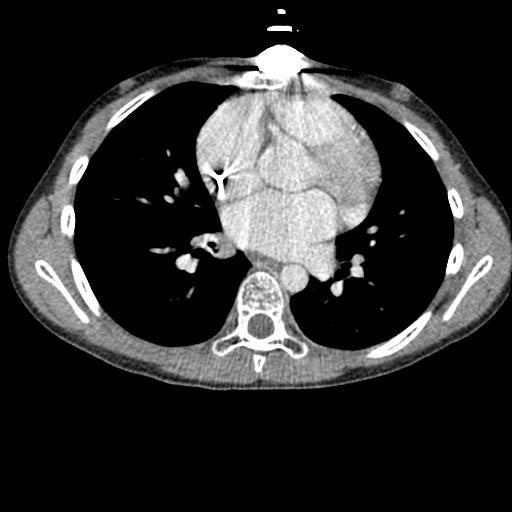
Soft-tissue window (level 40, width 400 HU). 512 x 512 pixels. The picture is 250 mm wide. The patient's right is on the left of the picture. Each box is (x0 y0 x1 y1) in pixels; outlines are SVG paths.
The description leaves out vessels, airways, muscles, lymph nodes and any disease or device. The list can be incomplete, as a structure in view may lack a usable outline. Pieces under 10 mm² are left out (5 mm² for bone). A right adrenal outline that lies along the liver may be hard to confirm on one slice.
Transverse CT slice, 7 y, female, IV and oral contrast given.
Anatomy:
Right lung at outline M185 81L235 88L207 118L196 138L197 168L213 198L221 227L218 231L196 236L192 242L221 259L240 251L249 260L250 267L238 287L225 322L215 335L192 345L162 346L126 331L99 304L75 254L73 202L77 184L91 156L112 128L163 89Z with a hole M178 170L187 178L184 186L174 177Z with a hole M185 253L197 260L196 269L191 273L181 270L175 263Z. Heart: outline M269 91H290L332 100L369 136L379 163V184L365 215L335 244L305 255L287 256L251 247L230 234L218 216L196 158L201 131L212 115L234 100Z. The spinal canal is at outline M257 314L266 315L273 323V331L267 337H254L250 335L248 332V323L250 319Z. The esophagus is at (251 253 278 272). Left lung at outline M337 95L375 106L412 136L439 175L453 220L451 248L443 278L425 309L396 334L359 349L330 347L312 340L300 328L290 307L291 298L312 279L330 281L329 290L334 296L342 293L344 281L334 276L341 264L337 258L336 239L367 217L382 182V165L374 142L354 115L335 99Z with a hole M355 253H360L365 259L362 278L349 275V260Z. Bones at outline M38 260H43L51 267L76 305L87 317L88 320L86 322L80 319L64 295L51 282L43 278L37 272L35 264Z; (60 206 74 234); (70 157 87 183); outline M72 261L76 262L80 266L87 280L89 287L97 302V313L91 310L77 288L72 272Z; outline M150 89L154 91V93L151 96L145 99L116 124L108 127V123L111 118L121 108L134 99L138 94L142 92L144 93Z; outline M253 271L268 273L273 282L280 287L282 300L280 319L285 332L295 342L302 340L299 343L304 344L307 348L305 354L300 357L290 355L281 347L262 350L239 345L224 355L214 352L216 344L231 334L239 324L238 296L248 275Z with a hole M260 311L273 320L275 329L269 337L263 339H257L247 332L248 319Z; outline M252 72H261L264 74L288 73L291 75L289 82L285 86L270 90L268 93V90L266 88H259L253 86L249 87L240 85L238 83L237 79L241 78L246 73L249 74Z; (253 355 264 371); outline M426 313L429 314L428 320L420 331L403 347L388 355H384L381 357L370 356V354L374 350L390 341Z; outline M407 123L417 128L431 142L438 154L436 158L432 157L418 142L407 128Z; outline M487 255L490 256L492 260L489 269L467 289L455 307L451 316L448 319H444V315L461 291L472 270L477 263Z; (447 244 463 272); (448 190 463 217). The skin surface is at outline M275 45L289 46L321 63L401 84L439 116L510 214L508 298L477 330L412 365L363 381L315 389L217 390L166 383L114 367L50 332L19 298L10 278L7 251L20 211L77 119L107 90L155 66L195 57H248Z.